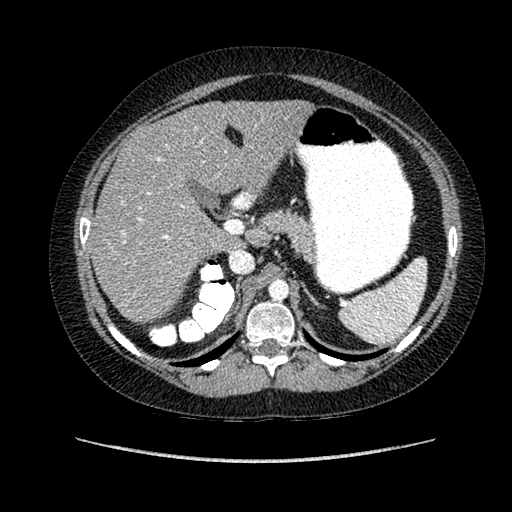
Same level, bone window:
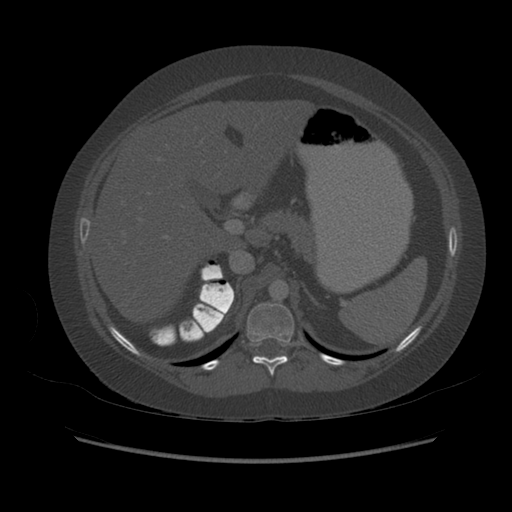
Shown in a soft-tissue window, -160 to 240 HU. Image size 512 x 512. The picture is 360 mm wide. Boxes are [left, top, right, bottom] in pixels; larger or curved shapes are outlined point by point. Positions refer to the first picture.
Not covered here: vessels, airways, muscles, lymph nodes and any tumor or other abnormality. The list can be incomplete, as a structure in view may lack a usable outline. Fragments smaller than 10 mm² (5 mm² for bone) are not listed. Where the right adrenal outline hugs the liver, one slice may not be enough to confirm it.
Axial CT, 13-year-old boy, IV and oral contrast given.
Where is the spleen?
Outline 420,256 427,260 426,286 413,320 395,341 383,345 371,343 358,337 342,324 337,314 339,310 357,295 385,284.
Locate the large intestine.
Outline 212,257 221,262 223,271 235,293 233,302 222,321 211,332 192,343 177,341 164,346 152,343 147,337 147,331 151,326 162,322 176,324 190,314 192,305 199,299 199,289 202,284 200,265.
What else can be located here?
- Liver: outline 280,100 308,100 311,106 258,192 237,189 219,193 193,178 184,177 182,180 183,187 203,213 219,228 240,238 243,246 216,251 199,261 178,301 165,315 146,322 125,317 102,289 89,253 89,237 100,196 123,145 142,128 191,106 216,101
- Gallbladder: outline 185,179 191,179 207,190 217,194 220,198 219,204 212,208 203,208 185,187
- Right lung: outline 226,341 230,341 229,346 214,359 210,359 199,365 188,364 188,361 199,358 211,352 219,346 221,346
- Duodenum: outline 239,191 255,193 257,195 250,206 246,209 234,207 230,202 230,199
- Right adrenal gland: [232, 283, 240, 314]
- Pancreas: outline 284,207 292,208 308,218 311,222 314,249 313,261 310,264 292,250 290,237 285,231 274,233 270,242 264,247 251,247 246,242 246,230 253,228 257,221 268,212
- Spinal canal: outline 267,339 276,339 282,345 282,349 271,357 267,356 259,350 259,344
- Stomach: outline 322,104 351,112 394,152 411,188 414,204 409,242 400,261 381,278 345,294 325,288 315,277 316,235 306,198 304,170 292,148 313,108
- Skeleton: outline 82,218 86,218 90,223 87,237 83,242 80,238 80,220; outline 111,326 116,329 134,346 139,352 139,355 130,351 114,337 109,328; [202, 360, 219, 370]; outline 268,303 281,304 291,315 293,321 293,332 290,336 289,342 285,345 274,337 266,337 262,339 259,344 251,345 251,341 247,335 248,316 259,304; outline 255,355 265,356 267,358 285,355 287,357 287,361 278,364 274,368 273,374 271,374 264,364 255,363 252,360 252,358; [320, 354, 343, 365]; outline 418,326 421,327 417,335 411,342 403,349 396,351 396,348 399,343; outline 452,227 455,229 457,237 457,245 453,255 450,254 448,247 448,236 449,231
- Outer skin contour: outline 234,46 314,48 342,54 371,66 398,84 421,106 455,148 471,176 481,207 485,237 485,265 477,303 461,339 446,361 415,389 392,401 323,419 224,421 185,417 135,403 107,386 79,355 62,325 50,286 48,250 54,207 72,162 119,103 148,77 190,56